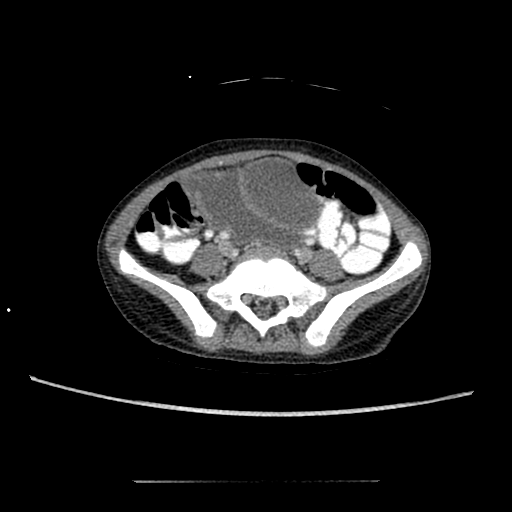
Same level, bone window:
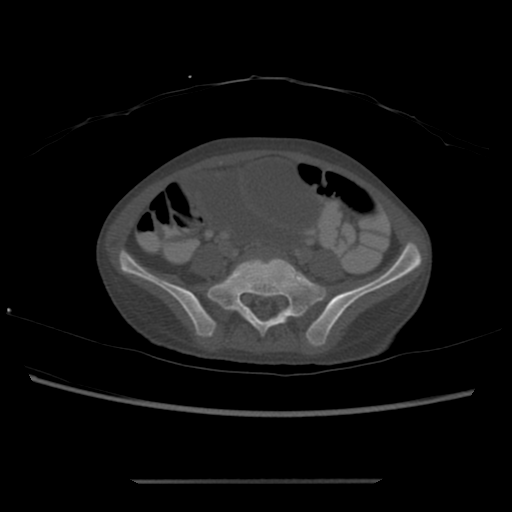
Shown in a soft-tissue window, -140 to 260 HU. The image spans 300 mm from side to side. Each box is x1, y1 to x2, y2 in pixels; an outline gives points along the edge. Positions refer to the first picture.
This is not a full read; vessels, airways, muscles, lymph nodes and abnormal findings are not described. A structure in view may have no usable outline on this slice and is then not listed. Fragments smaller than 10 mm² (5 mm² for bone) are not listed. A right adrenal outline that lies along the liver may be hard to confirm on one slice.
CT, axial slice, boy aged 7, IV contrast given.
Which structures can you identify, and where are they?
Small bowel: outline [297, 162, 311, 162, 349, 176, 380, 201, 391, 224, 391, 239, 374, 268, 361, 274, 349, 274, 331, 250, 306, 244, 302, 231, 315, 222, 322, 202, 298, 176]. Large bowel at outline [225, 167, 232, 167, 238, 172, 245, 199, 255, 213, 300, 234, 303, 241, 298, 249, 264, 241, 242, 244, 229, 232, 208, 227, 201, 232, 202, 240, 186, 263, 171, 263, 138, 245, 134, 226, 150, 200, 163, 187, 191, 172]. The bladder is at outline [270, 158, 289, 160, 298, 180, 319, 202, 319, 209, 306, 228, 293, 228, 276, 223, 257, 211, 251, 204, 244, 189, 242, 171, 254, 162]. Bone: outline [122, 250, 152, 275, 189, 290, 197, 298, 206, 313, 215, 322, 213, 333, 210, 336, 198, 335, 188, 314, 171, 294, 153, 282, 132, 273, 124, 272, 120, 268, 119, 262, 119, 255]; outline [273, 258, 285, 260, 311, 282, 324, 288, 325, 295, 321, 300, 309, 305, 303, 314, 289, 316, 285, 322, 270, 326, 262, 335, 237, 310, 225, 309, 209, 298, 207, 293, 242, 262, 251, 259, 266, 262] with a hole [244, 292, 262, 296, 284, 295, 290, 303, 276, 316, 263, 321, 240, 300, 239, 297]; outline [408, 242, 413, 243, 417, 247, 421, 257, 420, 264, 400, 278, 360, 296, 336, 320, 326, 336, 324, 343, 315, 346, 311, 344, 306, 337, 306, 332, 328, 302, 334, 296, 371, 282, 385, 273, 399, 257]. The body surface (skin) is at outline [227, 138, 293, 138, 333, 148, 372, 174, 420, 222, 431, 250, 427, 285, 415, 311, 379, 353, 332, 365, 259, 365, 206, 359, 154, 343, 119, 311, 106, 289, 97, 261, 98, 239, 108, 216, 129, 192, 172, 159, 200, 145].